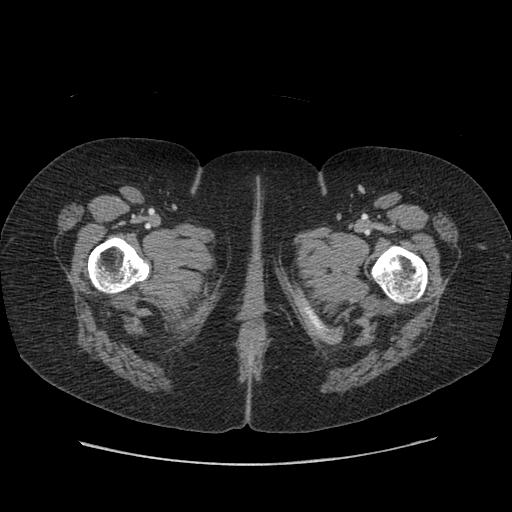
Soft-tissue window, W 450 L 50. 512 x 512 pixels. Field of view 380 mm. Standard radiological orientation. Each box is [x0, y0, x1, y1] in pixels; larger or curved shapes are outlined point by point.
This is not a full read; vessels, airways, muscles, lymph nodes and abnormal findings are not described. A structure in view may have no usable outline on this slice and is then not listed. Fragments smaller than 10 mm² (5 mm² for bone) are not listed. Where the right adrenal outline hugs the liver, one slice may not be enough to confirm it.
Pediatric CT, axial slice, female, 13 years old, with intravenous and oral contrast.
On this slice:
Right proximal femur: [88, 238, 148, 293]; about 13.4 cm² on this slice
Left proximal femur: [370, 246, 427, 303]; about 12.8 cm² on this slice
Outer skin contour: outline 107,138 171,142 203,161 231,152 270,150 322,164 345,150 378,146 422,152 453,164 482,188 510,230 510,292 489,357 474,371 419,399 355,423 308,433 270,433 249,428 199,433 159,427 116,415 55,387 28,365 14,338 1,292 1,227 20,194 45,166 76,146